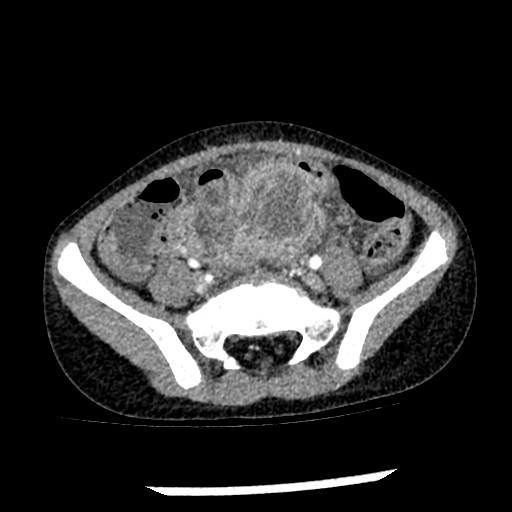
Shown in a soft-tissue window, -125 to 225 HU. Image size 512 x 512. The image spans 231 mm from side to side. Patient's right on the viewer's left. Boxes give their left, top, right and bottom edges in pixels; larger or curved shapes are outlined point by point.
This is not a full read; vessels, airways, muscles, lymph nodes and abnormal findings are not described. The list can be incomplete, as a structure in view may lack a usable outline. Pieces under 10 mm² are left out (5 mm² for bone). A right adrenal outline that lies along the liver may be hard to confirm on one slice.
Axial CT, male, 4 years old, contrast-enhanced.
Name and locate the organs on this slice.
- Small intestine: outline (210, 167) (227, 169) (237, 179) (235, 196) (220, 230) (220, 266) (214, 269) (204, 267) (186, 255) (176, 253) (172, 248) (169, 225) (188, 196) (196, 174)
- Large intestine: outline (171, 174) (180, 182) (185, 196) (167, 225) (169, 246) (145, 283) (139, 286) (126, 283) (110, 273) (98, 256) (96, 239) (100, 228) (113, 208) (150, 178); outline (277, 155) (305, 156) (328, 171) (334, 164) (346, 163) (383, 184) (409, 210) (412, 228) (405, 249) (383, 267) (371, 269) (362, 264) (362, 252) (376, 227) (359, 220) (352, 213) (339, 195) (334, 177) (333, 188) (324, 202) (327, 225) (319, 244) (309, 255) (281, 266) (259, 263) (239, 270) (229, 268) (221, 256) (221, 238) (238, 194) (242, 171)
- Skeleton: outline (70, 243) (77, 246) (90, 271) (111, 294) (141, 314) (160, 319) (172, 327) (199, 370) (200, 380) (197, 384) (187, 388) (180, 385) (158, 345) (143, 328) (107, 304) (87, 294) (60, 273) (57, 266) (58, 260); outline (265, 283) (292, 291) (296, 301) (304, 302) (302, 298) (306, 298) (321, 308) (337, 312) (337, 328) (331, 337) (293, 364) (290, 361) (303, 339) (302, 334) (293, 329) (227, 335) (221, 346) (238, 366) (234, 369) (226, 368) (222, 359) (202, 353) (187, 317) (228, 290) (242, 284) (257, 287); outline (433, 232) (437, 232) (445, 242) (447, 259) (392, 298) (377, 312) (365, 335) (358, 362) (353, 367) (341, 368) (336, 360) (355, 310) (394, 286) (415, 263)
- Outer skin contour: outline (260, 120) (305, 126) (347, 142) (426, 184) (452, 206) (469, 237) (476, 272) (473, 316) (461, 345) (442, 369) (412, 389) (318, 413) (265, 419) (156, 421) (119, 415) (99, 406) (65, 375) (46, 332) (42, 295) (44, 260) (54, 231) (68, 215) (101, 189) (173, 140) (212, 126)